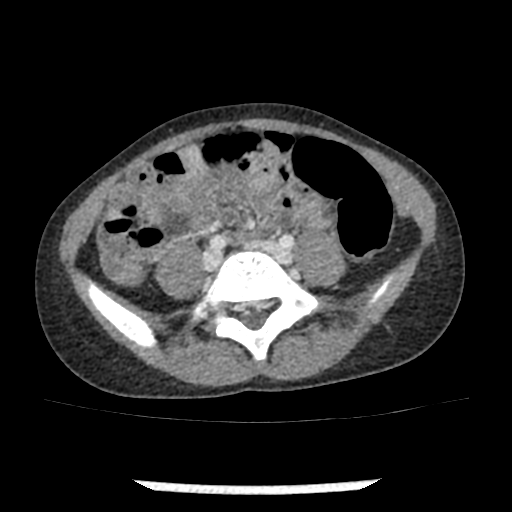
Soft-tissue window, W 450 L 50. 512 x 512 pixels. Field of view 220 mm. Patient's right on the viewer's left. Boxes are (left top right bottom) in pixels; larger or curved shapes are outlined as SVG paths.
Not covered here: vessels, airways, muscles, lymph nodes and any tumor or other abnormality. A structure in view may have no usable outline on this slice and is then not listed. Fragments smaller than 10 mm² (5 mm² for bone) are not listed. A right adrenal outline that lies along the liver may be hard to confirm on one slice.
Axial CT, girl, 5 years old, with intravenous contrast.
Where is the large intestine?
Outline M144 161L155 172L153 202L166 245L162 256L150 267L141 285L124 286L111 281L102 269L97 225L112 186L127 170Z; (243 132 262 155); outline M301 134L330 138L349 146L375 168L391 193L394 216L390 239L369 263H353L343 255L336 239L334 205L292 174L291 150Z.
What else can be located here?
Small intestine: outline M265 130L294 136L289 150L290 173L308 190L333 206V228L281 226L269 237L231 243L220 232L221 229H249L274 220L272 213H262L250 201L241 200L237 203L233 220H216L198 230L170 238L158 214L155 201L157 171L150 159L205 138L238 131L243 132L241 138L247 153L254 157L264 149Z
Skeleton: outline M91 284L116 303L144 321L153 336V344L150 346L138 344L120 331L104 316L96 308L89 295L88 289Z; outline M248 251L270 257L317 301L309 313L274 337L263 359H256L242 343L219 336L216 333V319L219 316L233 318L248 329L258 330L282 304L281 299L274 296L251 301L221 300L215 305L206 299L223 263L232 255Z
Outer skin contour: outline M245 103L289 104L323 114L400 152L436 181L453 209L463 245V286L450 322L426 350L401 365L316 387L197 399L131 398L94 387L76 375L56 354L38 314L35 267L48 221L79 184L154 128L197 110Z